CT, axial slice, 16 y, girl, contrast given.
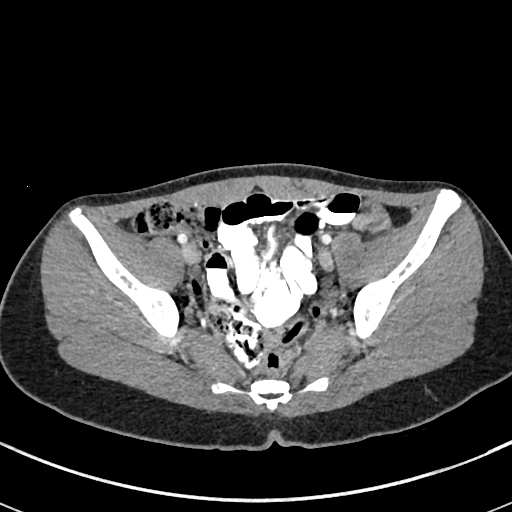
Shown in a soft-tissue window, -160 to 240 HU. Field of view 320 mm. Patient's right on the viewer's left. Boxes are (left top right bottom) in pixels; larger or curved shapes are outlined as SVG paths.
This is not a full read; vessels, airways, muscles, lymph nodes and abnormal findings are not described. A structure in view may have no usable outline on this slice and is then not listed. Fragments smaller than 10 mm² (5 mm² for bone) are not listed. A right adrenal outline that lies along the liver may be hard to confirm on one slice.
Structures:
- Small intestine: outline M341 191L357 193L362 203L348 222H327L313 235L311 268L317 290L306 294L289 318L261 330L263 350L259 361L249 371L245 369L230 354L208 321L198 316L186 286L192 267L199 265L202 295L207 301L210 288L203 265L204 255L211 252L232 254L217 238L222 209L253 192H263L276 200H305Z with a hole M295 207L305 210L290 222L295 234L283 254L280 257L275 255L279 244L275 237L276 226L271 224L266 236L267 245L258 256L253 248L258 239L247 225L280 221Z; (193 239 213 250)
- Large intestine: outline M162 200L194 207H220L221 213L215 235L202 239H192L185 233L147 237L138 235L132 228V218L146 205Z; (263 313 308 347); (308 273 338 320); (352 201 391 235)
- Rectum: (252 348 294 380)
- Skeleton: outline M76 208L80 209V213L95 228L117 260L137 280L148 287L166 292L173 300L178 312V322L176 332L172 337L162 336L147 320L136 303L102 271L86 237L69 215Z; (212 383 238 393); (249 379 291 409); (303 377 327 391); outline M443 189L451 190L458 196L459 206L444 222L429 255L395 289L376 328L367 337H360L356 333L353 312L358 293L368 284L385 278L406 257L419 237L438 194Z
- Outer skin contour: outline M267 163L307 164L386 180H434L451 184L465 193L510 247V378L441 417L400 433L322 449L272 447L262 451H218L150 443L78 423L31 398L1 369V292L28 246L63 205L80 196L136 190L205 170Z